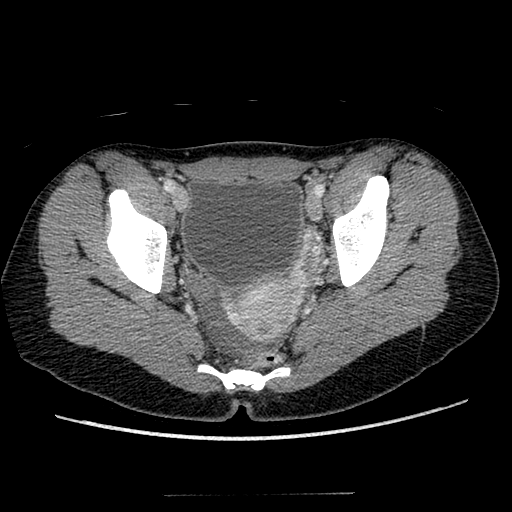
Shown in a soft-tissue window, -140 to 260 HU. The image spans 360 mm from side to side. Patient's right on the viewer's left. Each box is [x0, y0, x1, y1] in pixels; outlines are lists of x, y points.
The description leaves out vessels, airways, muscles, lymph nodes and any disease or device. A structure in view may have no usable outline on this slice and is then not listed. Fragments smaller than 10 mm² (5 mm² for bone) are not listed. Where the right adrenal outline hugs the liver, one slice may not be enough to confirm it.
Transverse CT slice, girl aged 16, with intravenous and oral contrast.
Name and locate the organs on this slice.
| Organ or tissue | Where |
|---|---|
| Bladder | outline 195,179 220,183 289,181 298,184 303,191 303,235 292,270 285,276 269,277 235,292 225,291 202,274 188,257 181,236 181,219 190,202 188,184 |
| Gonads | [187, 276, 206, 298]; [300, 254, 315, 280] |
| Uterus with cervix | outline 278,278 300,279 305,285 304,300 283,340 275,344 259,343 248,338 233,324 227,310 227,299 231,296 238,297 267,281 |
| Rectum | [230, 347, 281, 367] |
| Bone | outline 115,190 124,190 139,213 165,229 167,243 163,273 161,287 156,293 142,288 129,279 108,248 107,238 111,225 109,197; outline 204,364 210,366 223,374 228,373 232,370 249,370 261,375 266,375 277,368 287,368 289,370 289,373 287,375 270,378 260,389 255,389 250,385 244,385 240,383 236,384 233,388 229,389 216,375 200,371 198,369 201,365; outline 373,176 385,178 389,187 383,245 370,269 358,281 346,286 340,277 332,229 337,218 357,205 368,180 |
| Body surface (skin) | outline 364,138 401,140 440,160 466,190 497,263 499,290 487,322 472,337 407,383 358,407 313,419 266,423 238,413 218,422 179,421 138,413 77,390 34,367 20,353 1,295 1,271 36,197 59,172 81,155 101,146 124,142 158,148 187,148 244,140 326,146 |